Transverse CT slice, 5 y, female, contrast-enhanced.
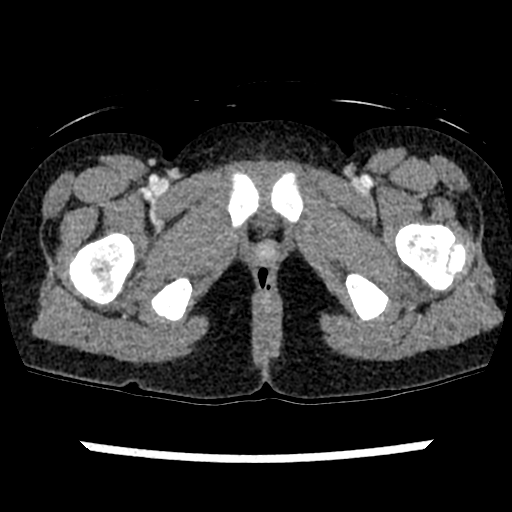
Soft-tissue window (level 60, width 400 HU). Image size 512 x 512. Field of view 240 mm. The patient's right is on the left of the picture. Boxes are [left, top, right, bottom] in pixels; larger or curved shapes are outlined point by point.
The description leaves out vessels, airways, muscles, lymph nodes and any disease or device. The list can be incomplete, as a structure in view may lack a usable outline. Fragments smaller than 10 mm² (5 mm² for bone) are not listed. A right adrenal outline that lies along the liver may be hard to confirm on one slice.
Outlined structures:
[{"structure": "bladder", "location": ["[251, 209, 281, 235]"]},
{"structure": "upper right femur", "location": ["outline 115,233 122,234 129,239 133,246 134,260 114,298 109,302 98,303 75,285 70,266 77,253 85,245"]},
{"structure": "upper left femur", "location": ["outline 409,224 445,226 453,232 463,246 463,267 455,281 446,289 432,288 397,254 395,236 403,226"]},
{"structure": "remaining bones", "location": ["[151, 278, 192, 320]", "[228, 173, 258, 226]", "[271, 173, 302, 221]", "[345, 274, 388, 320]"]},
{"structure": "body surface (skin)", "location": ["outline 242,120 298,122 338,140 349,140 379,126 423,125 456,137 486,162 496,176 510,210 510,302 493,348 477,371 440,385 406,392 303,399 262,391 232,398 194,399 134,388 108,389 83,385 43,375 26,363 1,302 1,221 41,162 63,144 90,134 138,134 173,150 210,128"]}]